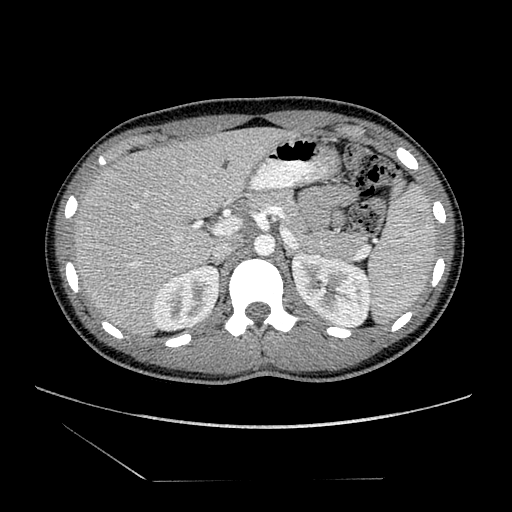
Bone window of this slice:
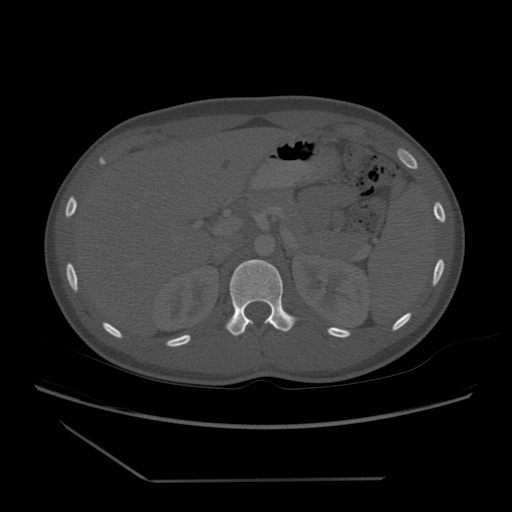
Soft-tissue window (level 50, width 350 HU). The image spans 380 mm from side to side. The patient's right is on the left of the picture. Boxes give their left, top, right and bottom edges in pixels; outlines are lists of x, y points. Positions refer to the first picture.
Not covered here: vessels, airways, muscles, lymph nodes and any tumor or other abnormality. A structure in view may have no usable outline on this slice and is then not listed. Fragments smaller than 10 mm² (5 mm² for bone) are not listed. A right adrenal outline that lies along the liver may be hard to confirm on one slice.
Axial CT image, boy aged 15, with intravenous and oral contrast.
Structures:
| Organ or tissue | Where |
|---|---|
| Spinal canal | left=245, top=302, right=269, bottom=320 |
| Liver | outline (253, 127) (278, 127) (296, 134) (277, 143) (260, 159) (230, 206) (213, 218) (209, 232) (218, 240) (210, 260) (170, 276) (156, 288) (150, 303) (155, 333) (147, 337) (138, 336) (114, 325) (98, 310) (86, 291) (75, 255) (76, 217) (95, 179) (114, 163) (139, 151) |
| Spleen | outline (407, 180) (419, 185) (429, 201) (435, 228) (435, 254) (429, 277) (414, 303) (394, 320) (378, 323) (370, 311) (368, 260) (386, 224) (394, 190) |
| Stomach | outline (308, 136) (324, 138) (335, 147) (340, 160) (340, 167) (335, 177) (318, 183) (262, 191) (255, 191) (248, 186) (257, 167) (274, 148) (285, 141) |
| Pancreas | outline (281, 189) (290, 189) (293, 192) (297, 209) (311, 232) (356, 232) (365, 236) (367, 242) (359, 251) (356, 260) (347, 261) (302, 250) (295, 235) (282, 222) (285, 212) (278, 205) (272, 204) (260, 209) (249, 209) (242, 204) (243, 198) (250, 194) |
| Small intestine | left=297, top=185, right=357, bottom=232 |
| Large intestine | outline (346, 143) (368, 148) (390, 159) (402, 170) (401, 177) (385, 194) (387, 200) (385, 218) (380, 231) (375, 236) (356, 231) (348, 219) (350, 206) (360, 197) (352, 187) (344, 167) (342, 152) |
| Right kidney | outline (206, 265) (215, 267) (219, 273) (218, 295) (209, 314) (190, 327) (171, 331) (159, 329) (151, 312) (153, 298) (159, 287) (173, 276) |
| Left kidney | outline (300, 253) (314, 254) (356, 266) (364, 273) (369, 288) (369, 304) (367, 315) (359, 325) (354, 327) (335, 325) (306, 304) (298, 292) (292, 274) (292, 259) |
| Bones | left=65, top=196, right=77, bottom=217; left=66, top=263, right=78, bottom=291; outline (105, 321) (118, 329) (122, 336) (120, 338) (117, 338) (107, 332) (102, 325) (102, 323); left=166, top=333, right=190, bottom=347; outline (246, 260) (269, 262) (278, 271) (283, 288) (282, 307) (295, 318) (289, 330) (285, 332) (276, 329) (270, 323) (264, 323) (271, 309) (262, 301) (253, 301) (246, 306) (244, 313) (252, 323) (246, 326) (243, 333) (236, 336) (226, 329) (226, 324) (234, 312) (229, 289) (230, 279) (237, 266); left=327, top=326, right=350, bottom=338; outline (407, 312) (411, 313) (408, 321) (401, 327) (393, 331) (392, 326) (394, 322); left=397, top=148, right=417, bottom=169; left=432, top=258, right=444, bottom=285; left=433, top=201, right=445, bottom=222 |
| Skin surface | outline (268, 96) (311, 96) (369, 108) (394, 122) (433, 159) (453, 192) (463, 226) (461, 269) (445, 309) (428, 332) (406, 352) (377, 369) (339, 381) (312, 383) (264, 376) (228, 385) (184, 385) (143, 377) (118, 367) (97, 353) (75, 331) (50, 285) (44, 240) (50, 210) (61, 185) (83, 154) (104, 134) (126, 120) (201, 100) |